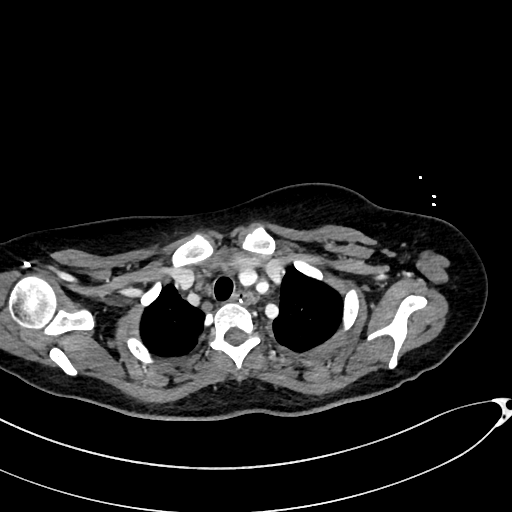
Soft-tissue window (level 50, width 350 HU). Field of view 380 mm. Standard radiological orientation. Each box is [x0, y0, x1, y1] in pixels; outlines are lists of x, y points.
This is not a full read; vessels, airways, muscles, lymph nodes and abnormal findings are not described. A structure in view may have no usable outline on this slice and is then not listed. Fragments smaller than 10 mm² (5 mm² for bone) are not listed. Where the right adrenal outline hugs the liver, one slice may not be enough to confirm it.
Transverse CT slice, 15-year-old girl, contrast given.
Outlined structures:
- Right lung: outline 168,285 171,285 183,300 203,313 202,328 197,335 196,343 190,350 180,355 159,355 151,351 144,343 140,333 144,311
- Spinal canal: outline 232,327 237,327 244,332 244,339 240,344 232,345 228,343 225,339 226,331
- Esophagus: outline 237,289 243,289 248,291 253,296 254,300 251,305 242,306 230,300
- Left lung: outline 291,268 323,283 336,292 341,299 341,317 332,334 320,343 301,351 278,341 273,328 273,323 280,313 282,280
- Skeleton: outline 29,277 35,277 44,281 51,288 55,296 53,313 49,320 41,327 21,326 10,315 10,296 12,291 20,281; outline 60,310 63,310 68,313 75,313 85,310 91,315 93,326 90,329 73,329 59,334 47,334 45,332 45,329; outline 53,348 59,349 65,355 76,371 75,374 73,375 67,373 50,357 49,353; outline 131,338 134,338 139,341 146,349 150,361 144,362 137,358 131,352 128,346 128,340; outline 158,282 161,285 159,293 152,301 146,305 143,305 141,302 142,296; outline 197,235 201,236 211,246 211,254 197,262 175,267 172,261 174,252 180,246; outline 228,304 237,306 250,316 252,329 250,332 247,332 236,325 231,325 224,333 223,340 230,345 237,347 251,337 259,338 259,342 249,350 239,367 225,352 214,349 210,345 215,339 215,322 213,320 208,324 205,323 206,316 208,314 210,314 213,319 217,312; outline 260,227 263,228 274,241 275,247 270,254 261,254 253,252 243,247 246,236 248,234 251,234 253,231; outline 296,261 302,261 317,269 321,273 322,277 319,279 297,269 294,265 294,262; outline 351,290 355,292 357,297 358,310 353,323 346,329 344,324 344,300 347,293; outline 410,295 423,297 426,300 426,304 422,308 414,310 408,316 406,324 406,336 397,352 396,364 391,368 389,366 389,363 394,352 394,339 389,334 382,334 371,339 368,339 368,336 388,326 394,319 400,304 404,299
- Outer skin contour: outline 312,182 343,186 384,208 443,220 463,234 476,251 487,280 483,311 470,334 433,369 382,395 317,413 294,417 247,413 206,421 134,417 77,399 52,395 1,371 1,242 40,230 111,218 209,212 278,188